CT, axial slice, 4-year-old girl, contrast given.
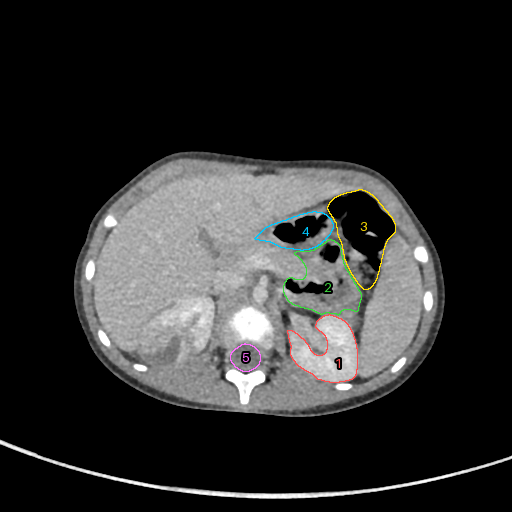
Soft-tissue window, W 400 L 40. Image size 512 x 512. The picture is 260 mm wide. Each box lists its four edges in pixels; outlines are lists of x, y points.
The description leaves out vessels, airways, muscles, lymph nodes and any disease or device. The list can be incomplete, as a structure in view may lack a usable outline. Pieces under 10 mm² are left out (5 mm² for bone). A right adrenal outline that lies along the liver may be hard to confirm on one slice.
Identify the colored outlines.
1: left kidney
2: small bowel
3: large bowel
4: stomach
5: vertebral canal
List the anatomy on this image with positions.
Liver: outline (197, 175) (287, 176) (358, 187) (273, 219) (217, 265) (205, 292) (180, 296) (157, 311) (138, 330) (135, 348) (125, 351) (110, 338) (96, 310) (94, 273) (98, 257) (120, 222) (148, 195) (165, 184) with a hole (201, 224) (209, 229) (222, 252) (216, 262) (209, 259) (197, 242) (196, 229)
Right kidney: outline (198, 296) (210, 296) (214, 303) (212, 326) (205, 346) (181, 363) (155, 367) (144, 362) (137, 351) (138, 336) (144, 326) (179, 299)
Gallbladder: outline (200, 226) (207, 229) (220, 252) (219, 257) (215, 260) (211, 259) (209, 253) (200, 244) (198, 240) (198, 228)
Vertebral canal: outline (244, 343) (254, 346) (259, 351) (260, 354) (259, 364) (249, 371) (242, 371) (238, 369) (230, 360) (231, 352) (235, 348)
Pancreas: outline (250, 241) (264, 242) (291, 254) (302, 264) (305, 271) (304, 275) (302, 277) (294, 277) (275, 262) (260, 253) (253, 253) (239, 263) (232, 263) (230, 260) (230, 256); left=342, top=311, right=355, bottom=325
Stomach: outline (312, 211) (326, 214) (333, 223) (330, 234) (315, 247) (303, 250) (285, 248) (269, 241) (254, 238) (265, 227) (271, 224)
Small bowel: outline (329, 239) (340, 245) (345, 267) (361, 293) (357, 311) (344, 309) (338, 315) (328, 312) (320, 314) (292, 304) (284, 295) (283, 285) (287, 278) (302, 279) (306, 274) (304, 264) (294, 252) (313, 250)
Left kidney: outline (328, 314) (344, 320) (353, 333) (357, 348) (357, 369) (352, 379) (339, 382) (317, 379) (298, 366) (290, 355) (291, 346) (287, 330) (292, 330) (303, 338) (315, 354) (321, 355) (326, 351) (326, 338) (315, 327) (315, 324) (319, 318)
Large bowel: outline (358, 189) (372, 194) (395, 223) (395, 232) (387, 240) (383, 250) (377, 278) (368, 289) (363, 289) (351, 274) (344, 259) (336, 223) (327, 209) (334, 197)
Spleen: outline (396, 236) (400, 236) (409, 246) (419, 271) (422, 292) (419, 318) (404, 349) (382, 369) (363, 376) (360, 373) (360, 335) (366, 308) (378, 284) (388, 244)
Bone: left=85, top=261, right=94, bottom=279; left=98, top=330, right=109, bottom=345; left=104, top=215, right=116, bottom=226; left=134, top=364, right=146, bottom=370; outline (231, 369) (234, 369) (242, 374) (248, 374) (259, 370) (264, 375) (263, 381) (256, 384) (251, 389) (247, 403) (243, 404) (240, 401) (240, 393) (237, 386) (226, 377) (226, 373); outline (248, 307) (251, 307) (263, 314) (271, 328) (268, 332) (264, 333) (259, 340) (253, 340) (248, 338) (242, 339) (240, 334) (231, 324) (234, 315) (243, 308); left=336, top=383, right=351, bottom=390; left=391, top=358, right=405, bottom=371; left=414, top=247, right=427, bottom=261; left=423, top=292, right=432, bottom=310
Body surface (skin): outline (186, 151) (267, 159) (351, 162) (374, 170) (395, 187) (435, 247) (444, 288) (443, 313) (435, 339) (422, 362) (404, 382) (373, 401) (344, 411) (283, 416) (196, 409) (168, 403) (127, 384) (101, 362) (84, 334) (74, 299) (76, 262) (90, 224) (103, 204) (143, 169) (166, 156)